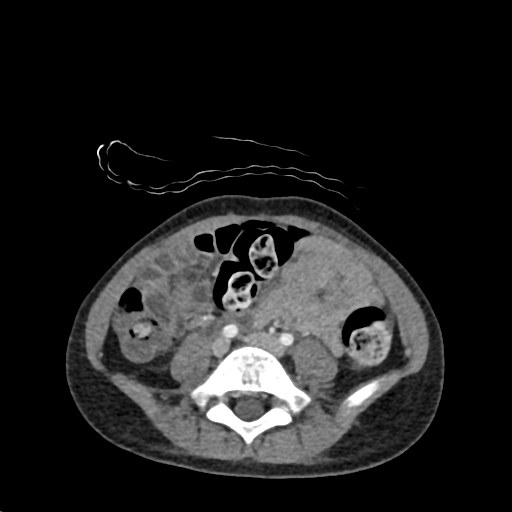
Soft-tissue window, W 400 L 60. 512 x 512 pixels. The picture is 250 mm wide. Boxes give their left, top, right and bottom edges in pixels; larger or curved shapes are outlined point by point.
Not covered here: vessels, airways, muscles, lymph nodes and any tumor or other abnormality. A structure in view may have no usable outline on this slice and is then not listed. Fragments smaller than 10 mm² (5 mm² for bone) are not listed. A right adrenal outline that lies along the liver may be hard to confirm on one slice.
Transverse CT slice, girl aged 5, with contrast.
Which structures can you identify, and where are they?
The large intestine is at outline (128, 286) (135, 286) (139, 289) (148, 314) (163, 324) (171, 333) (170, 343) (154, 357) (144, 362) (131, 361) (124, 355) (112, 324) (112, 314) (116, 302); outline (272, 226) (280, 226) (290, 234) (294, 243) (292, 256) (273, 276) (261, 283) (257, 298) (240, 314) (228, 314) (219, 310) (212, 300) (211, 287) (220, 262) (230, 255) (232, 246) (242, 231); outline (364, 305) (377, 306) (386, 314) (391, 326) (391, 340) (385, 356) (378, 363) (367, 367) (357, 367) (349, 362) (342, 347) (340, 334) (342, 322) (346, 315); 24.0 cm². The small intestine is at outline (248, 217) (293, 224) (325, 236) (353, 254) (380, 287) (385, 297) (383, 305) (363, 303) (353, 307) (341, 319) (338, 330) (342, 350) (340, 357) (336, 357) (314, 333) (289, 327) (279, 318) (258, 331) (246, 332) (232, 323) (217, 324) (213, 315) (205, 313) (196, 325) (177, 338) (166, 324) (150, 313) (146, 297) (135, 280) (139, 269) (150, 258) (191, 234) with a hole (273, 224) (284, 226) (294, 236) (296, 252) (293, 258) (280, 273) (263, 284) (260, 297) (240, 316) (219, 312) (209, 295) (209, 283) (216, 265) (227, 255) (235, 236) (244, 227); 38.7 cm². Bones at outline (244, 347) (256, 347) (271, 354) (293, 385) (309, 400) (294, 411) (285, 399) (273, 393) (262, 390) (234, 389) (220, 396) (212, 394) (203, 405) (198, 405) (192, 398) (192, 393) (233, 351); outline (220, 403) (225, 405) (235, 416) (245, 422) (255, 421) (274, 408) (286, 408) (291, 419) (286, 424) (273, 425) (265, 429) (248, 443) (239, 433) (225, 423) (214, 421) (207, 416) (208, 411); left=348, top=382, right=376, bottom=405. Skin surface at outline (219, 194) (298, 195) (325, 202) (369, 233) (417, 282) (441, 331) (444, 377) (433, 419) (407, 450) (375, 467) (342, 475) (312, 478) (227, 476) (167, 465) (126, 451) (102, 437) (82, 416) (70, 393) (65, 359) (72, 324) (84, 298) (106, 270) (145, 234) (188, 204).